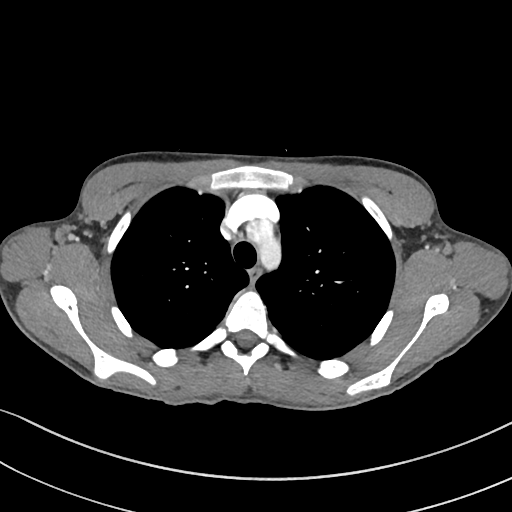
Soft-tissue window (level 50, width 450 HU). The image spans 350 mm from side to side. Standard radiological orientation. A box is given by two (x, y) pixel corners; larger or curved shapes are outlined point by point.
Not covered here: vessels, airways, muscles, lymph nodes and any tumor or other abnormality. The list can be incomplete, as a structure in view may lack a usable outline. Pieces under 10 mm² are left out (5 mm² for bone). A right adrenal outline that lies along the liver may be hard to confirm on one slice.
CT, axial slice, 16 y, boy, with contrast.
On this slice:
[{"structure": "spinal canal", "location": ["(236, 329)-(255, 348)"]},
{"structure": "right lung", "location": ["outline (177, 187) (193, 190) (199, 196) (215, 196) (223, 203) (219, 233) (229, 245) (233, 262) (245, 271) (248, 281) (233, 295) (219, 322) (202, 339) (185, 347) (161, 347) (140, 334) (124, 316) (114, 292) (111, 268) (116, 248) (142, 207) (157, 194)"]},
{"structure": "left lung", "location": ["outline (314, 186) (335, 188) (359, 203) (387, 238) (395, 260) (393, 287) (381, 318) (362, 341) (330, 359) (309, 357) (287, 343) (270, 320) (258, 291) (259, 278) (276, 270) (282, 261) (277, 198) (299, 194)"]},
{"structure": "thymus", "location": ["outline (245, 188) (261, 188) (267, 190) (266, 194) (246, 193) (237, 198) (232, 198) (231, 194) (234, 191)"]},
{"structure": "esophagus", "location": ["(248, 266)-(263, 286)"]},
{"structure": "bones", "location": ["outline (58, 285) (68, 288) (75, 296) (79, 322) (90, 341) (112, 357) (145, 370) (155, 380) (154, 384) (126, 371) (116, 371) (105, 378) (101, 378) (96, 375) (94, 371) (94, 355) (91, 348) (74, 327) (67, 314) (53, 300) (50, 293) (51, 288)", "outline (127, 213) (129, 213) (130, 215) (129, 223) (114, 248) (111, 251) (108, 251) (108, 242) (110, 236) (120, 220)", "outline (113, 307) (116, 307) (119, 310) (129, 325) (131, 336) (125, 335) (118, 327) (112, 315) (111, 310)", "(153, 349)-(177, 366)", "outline (218, 328) (224, 329) (226, 334) (221, 341) (214, 343) (206, 349) (193, 349) (196, 345)", "(211, 166)-(292, 188)", "outline (227, 340) (232, 343) (237, 350) (238, 355) (250, 356) (252, 350) (258, 344) (261, 343) (266, 344) (268, 347) (266, 352) (261, 357) (259, 357) (250, 366) (248, 372) (244, 374) (242, 366) (233, 358) (226, 355) (223, 352) (221, 347) (222, 344)", "outline (250, 291) (254, 292) (259, 297) (264, 306) (267, 332) (277, 336) (293, 353) (293, 355) (279, 349) (274, 343) (270, 343) (264, 337) (259, 336) (248, 328) (245, 327) (237, 331) (230, 331) (228, 329) (226, 325) (226, 318) (231, 309) (243, 294)", "(319, 359)-(348, 378)", "outline (437, 294) (445, 294) (447, 296) (447, 309) (443, 313) (436, 314) (429, 319) (421, 333) (395, 365) (391, 373) (389, 383) (380, 387) (362, 390) (353, 394) (348, 393) (347, 390) (351, 385) (381, 371) (400, 354) (419, 329) (423, 319) (426, 302) (431, 296)", "outline (363, 198) (368, 198) (371, 200) (381, 211) (391, 230) (391, 237) (387, 235) (375, 218) (365, 207) (362, 201)", "outline (389, 311) (392, 312) (389, 325) (381, 339) (377, 343) (372, 345) (372, 334) (384, 315)"]},
{"structure": "skin surface", "location": ["outline (148, 151) (359, 156) (403, 166) (425, 181) (448, 225) (486, 242) (510, 259) (510, 299) (468, 342) (420, 376) (395, 391) (349, 407) (310, 411) (236, 401) (173, 404) (91, 383) (29, 339) (1, 304) (0, 242) (24, 226) (56, 220) (69, 213) (85, 180) (102, 163) (124, 154)"]}]